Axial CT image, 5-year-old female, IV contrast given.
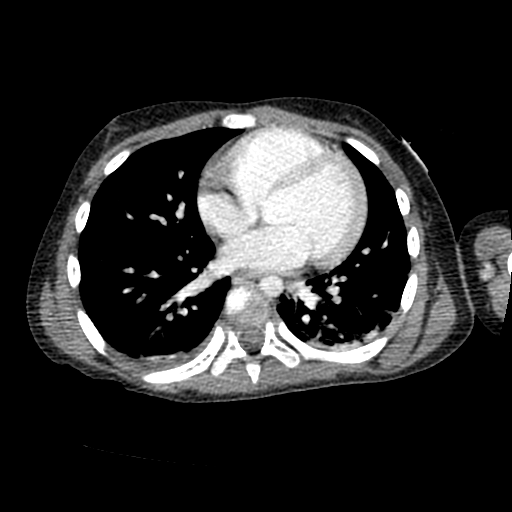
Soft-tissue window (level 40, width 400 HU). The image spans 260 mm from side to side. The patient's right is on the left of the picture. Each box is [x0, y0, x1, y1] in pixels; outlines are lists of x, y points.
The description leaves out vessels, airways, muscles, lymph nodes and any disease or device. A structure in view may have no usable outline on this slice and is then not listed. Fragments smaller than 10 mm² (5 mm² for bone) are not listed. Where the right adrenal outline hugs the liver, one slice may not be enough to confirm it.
Structures:
Spinal canal: [239, 324, 263, 350]. Right lung at outline 211,128 236,132 205,160 195,185 197,215 213,245 213,253 201,268 196,265 189,268 194,277 162,301 157,310 170,323 180,317 185,318 191,311 199,310 198,296 227,279 229,285 224,291 221,308 205,336 195,344 189,343 181,349 163,347 157,350 154,338 165,339 164,327 160,323 148,330 142,344 146,346 144,350 119,349 100,332 80,292 80,239 94,197 104,181 139,150 156,142 with a hole 181,199 186,203 186,216 177,224 173,212 with a hole 152,211 163,215 168,225 164,227 150,220 147,215 with a hole 128,265 137,267 137,271 123,274 119,270 with a hole 150,269 164,275 158,280 144,278 142,274 with a hole 128,285 136,288 123,295 120,290 with a hole 143,291 149,292 147,297 135,305 134,299. The left lung is at outline 346,146 368,160 391,187 405,230 409,269 404,274 405,283 397,307 382,309 386,319 380,318 371,328 341,330 321,312 317,328 311,333 308,328 312,316 306,312 296,322 304,328 295,333 278,307 284,300 290,300 294,312 302,304 315,314 320,306 328,305 327,301 339,305 342,302 340,285 348,277 338,267 356,248 368,223 366,183 with a hole 388,231 388,246 382,250 381,242; [310, 276, 325, 294]. Heart at outline 266,127 291,128 323,140 340,150 359,172 366,194 365,222 351,249 327,270 299,276 257,271 230,259 206,231 198,206 198,187 206,163 233,137. Esophagus at [245, 273, 254, 282]. The bones are at [67, 256, 80, 286]; [75, 203, 89, 231]; outline 80,311 89,318 100,335 103,341 103,352 100,352 96,349 84,333 79,324 78,319 78,313; [104, 151, 128, 173]; outline 217,327 221,328 224,338 212,360 205,369 188,378 166,383 153,383 145,378 150,374 178,367 194,359 206,348 211,341; outline 229,332 231,332 237,338 240,347 245,352 245,355 240,357 232,357 225,365 223,370 217,375 214,375 212,373 212,368 228,345; [224, 114, 255, 127]; [227, 288, 249, 309]; [246, 364, 259, 382]; outline 269,322 271,323 274,329 275,337 286,347 297,354 299,361 296,365 290,367 271,353 262,353 261,349 265,341 265,330; outline 281,322 300,341 315,350 323,352 340,352 342,350 349,350 364,346 382,338 385,340 385,343 374,355 366,360 357,363 343,363 340,361 329,359 324,356 316,356 307,359 295,346 280,334 278,328; [348, 139, 378, 163]; [396, 189, 409, 214]; [401, 275, 417, 310]; [407, 227, 419, 256]. Skin surface at outline 284,96 345,102 372,114 420,158 447,213 455,222 466,222 486,212 499,212 510,217 510,304 501,320 493,327 477,329 450,355 410,375 388,381 344,384 241,401 171,401 91,377 51,359 36,342 28,323 28,280 46,225 70,171 88,143 117,116 154,104 180,100 244,103.